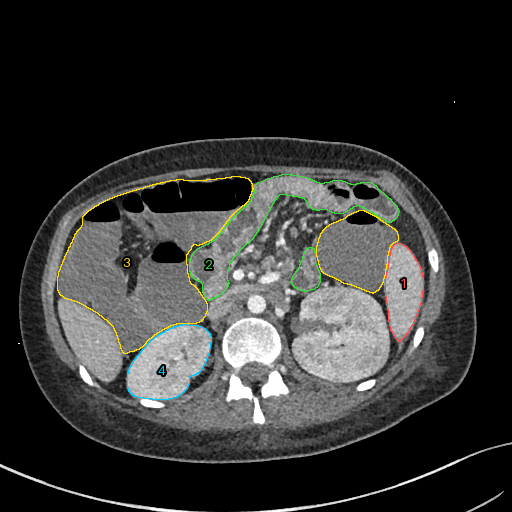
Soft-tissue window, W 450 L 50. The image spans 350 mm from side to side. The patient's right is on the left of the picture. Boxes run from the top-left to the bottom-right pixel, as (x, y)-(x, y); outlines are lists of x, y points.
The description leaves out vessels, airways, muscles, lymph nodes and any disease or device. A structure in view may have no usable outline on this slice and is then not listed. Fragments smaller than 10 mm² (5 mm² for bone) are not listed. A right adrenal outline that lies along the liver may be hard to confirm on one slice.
Axial CT, 15 y, female, with contrast.
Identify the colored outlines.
1: spleen
2: small intestine
3: large intestine
4: right kidney
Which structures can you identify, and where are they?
- Liver: outline (59, 298) (83, 306) (112, 328) (122, 359) (121, 369) (113, 381) (106, 382) (95, 376) (74, 351) (58, 313); 14.8 cm²
- Large intestine: outline (231, 176) (251, 181) (253, 189) (248, 201) (211, 240) (194, 244) (186, 255) (189, 280) (207, 303) (207, 311) (201, 321) (171, 325) (139, 349) (123, 353) (113, 327) (105, 319) (59, 294) (58, 271) (74, 234) (82, 224) (82, 216) (88, 210) (114, 196) (160, 182); outline (358, 210) (378, 217) (398, 234) (398, 240) (389, 248) (383, 282) (373, 293) (323, 273) (316, 256) (316, 245) (322, 230); 115.6 cm²
- Right kidney: outline (182, 324) (198, 325) (210, 333) (209, 353) (201, 370) (189, 378) (187, 388) (176, 397) (152, 399) (132, 395) (127, 388) (127, 373) (133, 360) (155, 336); 21.3 cm²
- Small intestine: outline (281, 174) (303, 176) (320, 183) (332, 180) (351, 184) (371, 182) (397, 206) (398, 215) (388, 222) (358, 205) (343, 213) (316, 210) (301, 197) (280, 194) (254, 237) (230, 262) (228, 286) (221, 294) (208, 300) (202, 292) (202, 284) (190, 274) (191, 255) (213, 240) (249, 202) (257, 182); (290, 247)-(320, 291); 37.5 cm²
- Duodenum: (230, 283)-(268, 299); 2.0 cm²
- Spinal canal: (238, 362)-(268, 381)
- Left kidney: outline (334, 286) (352, 287) (373, 298) (383, 311) (388, 333) (389, 351) (383, 365) (374, 373) (352, 381) (335, 382) (312, 374) (300, 365) (292, 352) (292, 342) (297, 336) (316, 329) (335, 331) (338, 328) (323, 321) (299, 318) (300, 305) (305, 297) (315, 290); 33.6 cm²
- Spleen: outline (395, 243) (401, 243) (411, 251) (420, 266) (423, 277) (423, 290) (419, 309) (409, 331) (400, 341) (395, 338) (390, 330) (385, 296) (385, 277) (389, 255); 13.2 cm²
- Bones: (80, 366)-(92, 384); (140, 399)-(163, 407); (222, 318)-(280, 368); outline (233, 374) (239, 378) (244, 386) (248, 387) (251, 390) (252, 395) (257, 399) (264, 418) (264, 421) (262, 423) (257, 423) (253, 419) (255, 406) (253, 398) (240, 398) (230, 400) (227, 399) (230, 378); (261, 371)-(287, 397); (357, 380)-(374, 390); (413, 328)-(423, 346); (428, 250)-(438, 271)
- Skin surface: outline (253, 136) (343, 142) (370, 148) (400, 163) (431, 191) (459, 237) (473, 286) (475, 345) (463, 379) (444, 397) (380, 433) (331, 451) (303, 457) (244, 463) (172, 461) (120, 451) (84, 435) (61, 416) (42, 392) (22, 342) (18, 312) (20, 284) (36, 233) (52, 208) (69, 190) (116, 160) (179, 142)